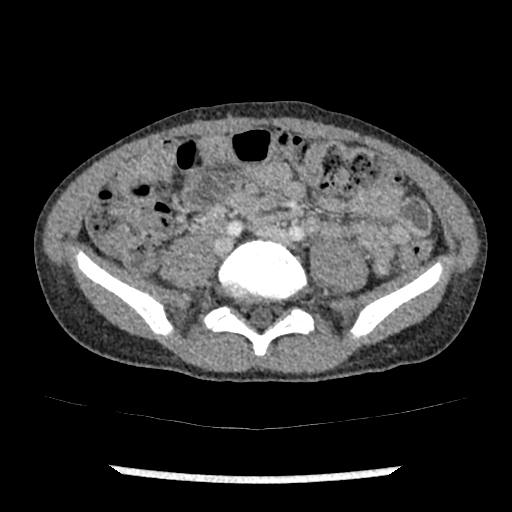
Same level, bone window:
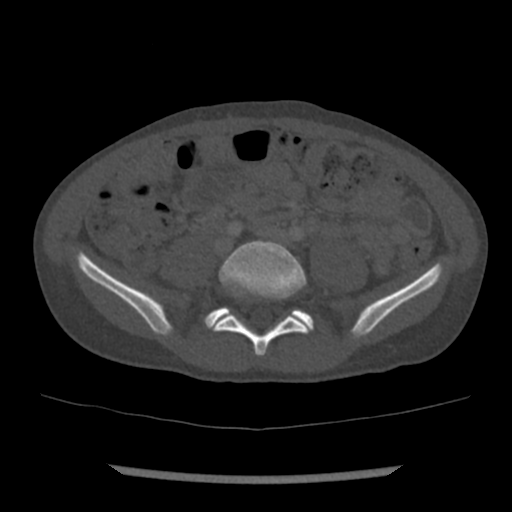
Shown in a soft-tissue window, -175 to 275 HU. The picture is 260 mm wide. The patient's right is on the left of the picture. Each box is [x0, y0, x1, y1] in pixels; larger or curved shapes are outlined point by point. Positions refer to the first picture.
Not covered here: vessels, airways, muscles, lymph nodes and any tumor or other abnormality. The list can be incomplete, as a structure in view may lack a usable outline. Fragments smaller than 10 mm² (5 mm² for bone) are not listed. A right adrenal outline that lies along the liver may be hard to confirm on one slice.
Axial CT image, male, 9 years old, IV contrast given.
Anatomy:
Large intestine: outline 166,137 177,142 171,178 162,190 163,198 172,209 173,234 163,242 157,268 147,275 137,276 120,260 108,257 97,247 86,229 86,214 96,195 124,163; outline 279,125 292,133 314,140 338,140 347,147 361,146 400,169 404,179 398,184 379,181 351,195 319,191 300,178 287,158 274,156 273,133; [399, 239, 432, 267]; 35.8 cm²
Small intestine: outline 259,127 270,130 272,157 285,162 297,182 316,192 336,195 344,200 380,183 400,186 409,196 417,197 426,204 432,220 430,231 397,244 389,271 379,275 373,267 374,258 355,236 332,237 308,232 302,224 304,218 315,217 345,225 361,220 364,217 361,215 329,211 310,198 280,200 252,215 226,206 206,210 185,206 180,195 182,176 175,162 179,145 190,137 230,134; outline 281,211 293,212 295,214 291,218 278,219 267,223 255,230 251,230 249,228 249,221 252,218 256,216; 37.6 cm²
Bones: outline 80,252 113,277 147,294 158,302 163,307 165,317 171,326 171,330 165,335 156,333 128,303 89,278 78,266 76,257; outline 221,307 228,308 233,315 259,335 264,334 295,309 307,313 312,318 313,328 307,333 290,332 278,335 269,342 262,355 257,355 254,352 251,340 243,334 230,331 214,331 206,325 204,321 205,317 213,310; outline 267,241 282,245 297,260 305,275 305,284 290,295 280,298 266,297 249,291 234,293 220,280 219,272 224,261 243,244; outline 437,263 441,266 441,273 438,280 431,287 400,304 368,333 358,337 352,333 352,328 360,313 366,306 404,288
Skin surface: outline 272,101 305,102 372,124 430,157 470,195 483,220 486,257 473,307 455,338 443,350 423,361 311,382 200,379 115,361 78,343 63,329 48,306 34,257 36,225 57,186 93,155 170,115 225,103